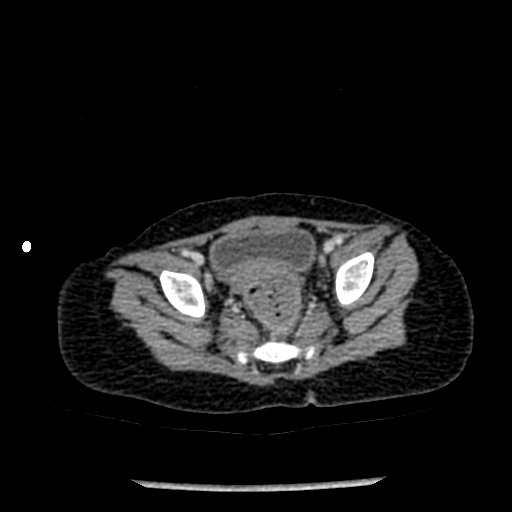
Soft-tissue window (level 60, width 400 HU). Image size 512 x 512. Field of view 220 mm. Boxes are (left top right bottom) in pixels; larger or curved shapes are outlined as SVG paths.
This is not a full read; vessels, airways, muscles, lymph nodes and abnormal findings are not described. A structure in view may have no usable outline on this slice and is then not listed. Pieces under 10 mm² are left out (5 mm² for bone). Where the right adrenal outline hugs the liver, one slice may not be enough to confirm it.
Pediatric CT, axial slice, girl, younger than 2 years, IV and oral contrast given.
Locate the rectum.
Outline M278 273L295 275L301 292L297 321L293 331L288 335L276 332L264 325L251 311L242 295V287L247 282L255 278Z.
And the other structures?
Urinary bladder: outline M285 228L305 230L313 239L315 256L312 265L305 271L267 259L250 261L226 272H219L212 267L209 249L216 238L241 230Z
Uterus and cervix: outline M258 261H268L280 264L291 269V272L266 273L248 279L241 285L239 294H237L227 285L223 278V274L231 272L246 264Z
Skeleton: (160 270 204 317); (238 353 245 362); (254 342 299 361); (306 348 313 357); (336 252 373 304)
Outer skin contour: outline M272 192L330 196L376 208L420 230L452 259L465 281L474 324L468 359L453 380L420 395L368 403L200 414L102 393L85 386L71 374L59 349L56 305L60 286L74 267L132 238L183 207L217 198Z